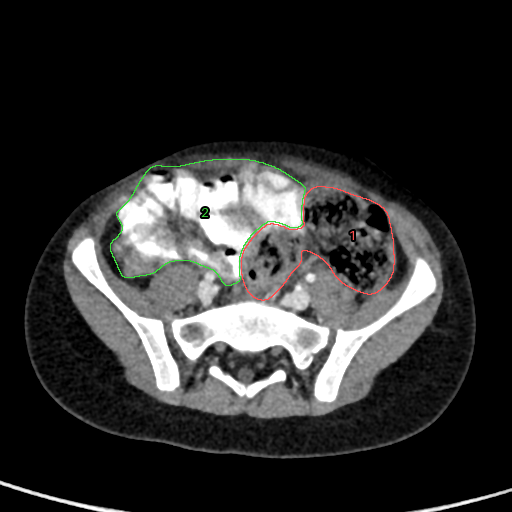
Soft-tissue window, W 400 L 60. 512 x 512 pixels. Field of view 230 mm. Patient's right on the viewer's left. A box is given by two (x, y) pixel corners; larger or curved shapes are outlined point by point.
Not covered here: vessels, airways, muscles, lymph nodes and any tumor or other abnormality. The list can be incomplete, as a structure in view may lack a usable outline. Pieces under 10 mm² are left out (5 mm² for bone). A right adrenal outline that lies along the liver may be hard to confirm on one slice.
Transverse CT slice, girl aged 5, contrast given.
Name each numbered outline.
1: large intestine
2: small intestine
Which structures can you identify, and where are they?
| Structure | Location |
|---|---|
| Small intestine | outline (212, 159) (263, 162) (300, 182) (305, 187) (302, 224) (289, 227) (268, 221) (257, 229) (241, 251) (240, 279) (231, 285) (225, 285) (212, 269) (189, 260) (170, 261) (146, 275) (122, 276) (110, 251) (110, 243) (122, 229) (116, 212) (129, 199) (145, 172) (155, 165) (179, 166); 33.4 cm² |
| Large intestine | outline (316, 186) (337, 188) (384, 208) (393, 238) (391, 277) (377, 292) (363, 293) (342, 283) (321, 258) (303, 250) (299, 265) (271, 297) (264, 300) (253, 297) (247, 291) (241, 274) (244, 248) (266, 224) (300, 228) (304, 224) (304, 197); 22.2 cm² |
| Bones | outline (87, 238) (93, 241) (97, 264) (107, 285) (120, 301) (140, 317) (159, 320) (162, 323) (167, 347) (178, 371) (179, 383) (172, 390) (161, 390) (157, 386) (152, 364) (136, 329) (122, 311) (74, 263) (73, 251); outline (245, 302) (275, 307) (317, 326) (326, 327) (329, 331) (326, 344) (309, 354) (311, 361) (302, 369) (295, 364) (290, 351) (280, 344) (251, 351) (240, 350) (218, 340) (206, 346) (195, 359) (190, 359) (184, 353) (174, 337) (174, 320); outline (212, 366) (217, 367) (224, 375) (231, 377) (246, 388) (256, 382) (267, 380) (278, 370) (282, 370) (284, 372) (285, 378) (283, 380) (276, 381) (266, 385) (249, 397) (245, 394) (240, 395) (225, 382) (212, 375) (209, 370); outline (418, 259) (423, 260) (428, 265) (435, 279) (433, 291) (369, 335) (361, 343) (347, 365) (335, 398) (329, 402) (319, 400) (315, 395) (316, 380) (330, 355) (337, 331) (339, 329) (344, 331) (359, 330) (385, 315) (401, 298) (414, 273) |
| Skin surface | outline (228, 127) (291, 127) (345, 142) (423, 199) (450, 230) (463, 256) (471, 283) (476, 319) (475, 342) (469, 368) (458, 392) (443, 413) (423, 430) (393, 445) (333, 457) (264, 459) (209, 454) (100, 431) (62, 408) (40, 383) (26, 348) (24, 309) (35, 266) (58, 227) (79, 203) (112, 180) (200, 132) |